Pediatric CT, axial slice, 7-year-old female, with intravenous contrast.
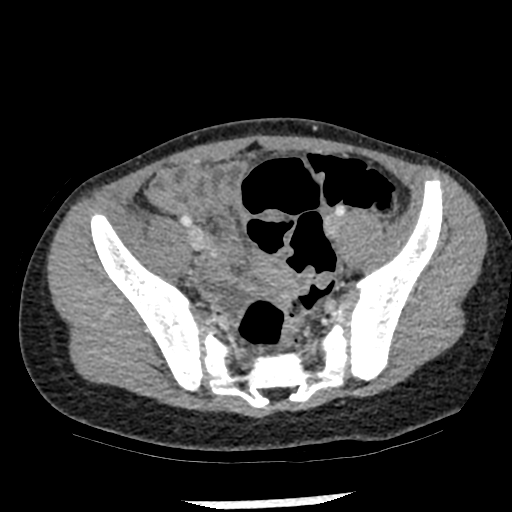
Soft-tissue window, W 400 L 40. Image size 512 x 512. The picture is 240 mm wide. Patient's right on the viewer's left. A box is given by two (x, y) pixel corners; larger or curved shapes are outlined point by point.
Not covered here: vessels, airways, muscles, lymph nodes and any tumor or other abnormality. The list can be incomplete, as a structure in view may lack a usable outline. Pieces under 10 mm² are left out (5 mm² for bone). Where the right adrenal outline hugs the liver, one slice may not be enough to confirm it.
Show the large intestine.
Outline (292, 152) (340, 153) (371, 161) (397, 184) (399, 208) (397, 214) (390, 218) (344, 205) (334, 205) (324, 213) (325, 232) (343, 267) (341, 283) (322, 302) (319, 310) (305, 320) (303, 338) (297, 347) (262, 351) (244, 344) (236, 335) (236, 322) (242, 310) (258, 297) (287, 304) (298, 289) (299, 280) (284, 262) (261, 253) (247, 239) (239, 213) (238, 185) (243, 174) (260, 160); 38.7 cm².
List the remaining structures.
Small intestine: outline (237, 159) (247, 162) (236, 185) (241, 234) (257, 252) (287, 266) (298, 283) (285, 303) (267, 296) (251, 298) (232, 323) (201, 296) (193, 280) (194, 263) (209, 243) (204, 228) (190, 215) (157, 209) (148, 201) (145, 191) (154, 174) (163, 166) (213, 165); 24.2 cm²
Bones: outline (95, 215) (105, 217) (122, 244) (145, 269) (173, 286) (188, 301) (188, 309) (198, 330) (202, 373) (195, 389) (186, 389) (178, 382) (145, 322) (104, 269) (91, 232) (91, 220); outline (336, 325) (341, 327) (346, 340) (347, 357) (340, 384) (317, 389) (304, 401) (290, 399) (290, 396) (297, 392) (298, 384) (257, 387) (257, 392) (268, 401) (262, 407) (253, 406) (240, 395) (219, 394) (212, 390) (210, 381) (217, 377) (207, 370) (204, 360) (207, 355) (204, 341) (209, 333) (226, 348) (223, 357) (226, 372) (230, 378) (235, 379) (217, 386) (235, 388) (253, 398) (247, 376) (255, 368) (258, 358) (293, 354) (299, 359) (301, 370) (308, 375) (305, 378) (308, 387) (323, 381) (324, 378) (318, 375) (326, 366) (323, 341); outline (434, 180) (439, 182) (442, 200) (436, 245) (401, 309) (386, 364) (375, 376) (361, 378) (352, 373) (350, 361) (349, 323) (361, 291) (357, 284) (389, 263) (403, 249) (419, 218) (425, 183)
Skin surface: outline (266, 117) (302, 117) (330, 122) (434, 157) (470, 180) (510, 227) (510, 302) (487, 362) (466, 399) (446, 417) (393, 439) (333, 442) (259, 452) (202, 452) (161, 447) (89, 427) (63, 414) (45, 398) (33, 380) (22, 355) (18, 331) (24, 273) (40, 236) (58, 207) (85, 180) (172, 138) (216, 124)